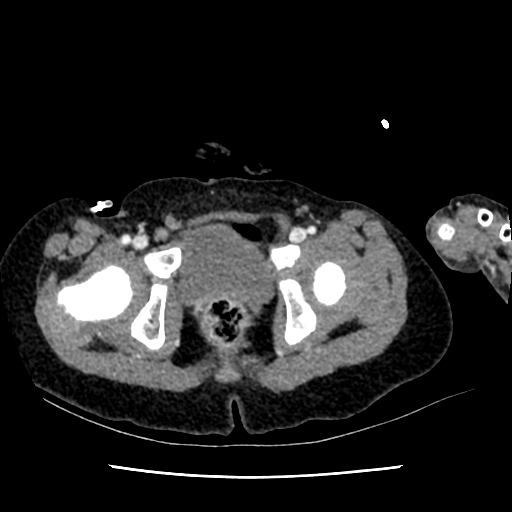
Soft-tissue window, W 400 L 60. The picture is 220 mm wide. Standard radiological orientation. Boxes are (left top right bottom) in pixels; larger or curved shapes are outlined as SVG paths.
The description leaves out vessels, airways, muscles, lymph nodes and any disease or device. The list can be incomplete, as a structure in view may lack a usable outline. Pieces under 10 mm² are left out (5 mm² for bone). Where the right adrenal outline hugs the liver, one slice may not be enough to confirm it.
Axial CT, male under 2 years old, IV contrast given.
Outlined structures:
Large intestine at outline M232 221L255 224L260 229L265 239V244L263 247L258 249L252 243L236 232L229 225V223Z. Urinary bladder: outline M210 223L223 224L235 232L258 251L267 265L273 292L258 310L230 295H214L191 305H184L179 300L178 286L184 260L182 235L194 226Z. The rectum is at (199 297 251 353). The right femoral head is at outline M109 265H115L123 269L129 279L131 298L128 304L115 317L88 322L78 320L58 302L59 291L66 286L85 282Z. Left femoral head: (314 261 345 305). The other bones are at (131 283 167 349); (144 247 181 278); (271 245 300 269); (279 279 316 344); (438 224 453 239); (478 209 492 226); (499 224 510 241). The outer skin contour is at outline M263 172L333 198L366 206L414 237L420 236L432 217L450 201L471 194L488 198L510 212V289L495 287L476 275L450 273L445 278V290L451 310V335L445 351L430 369L350 417L305 423L271 433L233 431L213 437H194L152 431L103 419L73 407L45 391L34 380L1 305L4 298L0 271L1 248L32 216L59 200L77 198L88 203L98 215L107 217L120 209L131 192L154 180L198 174L254 176Z.